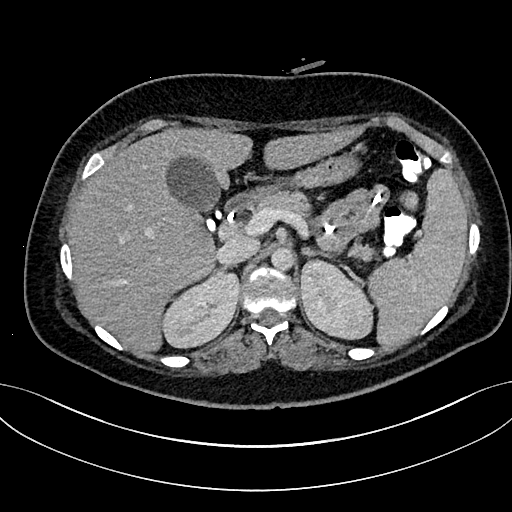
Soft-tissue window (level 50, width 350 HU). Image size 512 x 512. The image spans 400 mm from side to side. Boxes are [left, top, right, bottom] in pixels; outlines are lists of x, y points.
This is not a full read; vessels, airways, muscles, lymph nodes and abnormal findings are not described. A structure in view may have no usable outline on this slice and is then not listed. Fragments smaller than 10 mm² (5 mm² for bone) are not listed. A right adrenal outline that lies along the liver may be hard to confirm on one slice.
Axial CT image, 15 y, male, with contrast.
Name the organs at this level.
Liver, right kidney, gallbladder, large bowel, duodenum, stomach, pancreas, vertebral canal, left adrenal, left kidney, small bowel and spleen.
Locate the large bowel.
Outline 215,209 221,211 222,218 217,219 215,221 217,227 216,231 215,233 211,233 205,223 205,218 209,213; outline 393,203 397,203 400,205 416,220 416,224 401,238 401,244 397,247 394,256 386,259 381,255 380,252 380,248 384,242 383,211 386,206; outline 398,139 406,139 411,141 419,152 427,156 431,160 431,165 415,182 407,181 403,177 403,165 396,159 394,155 394,143.
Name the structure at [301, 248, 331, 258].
Left adrenal.
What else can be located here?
Liver: outline 188,128 243,135 251,139 252,148 242,163 226,171 229,178 227,189 221,185 214,163 203,155 176,153 166,162 163,188 175,203 201,219 213,242 215,264 205,277 183,287 167,301 161,313 159,348 154,352 141,351 104,327 84,302 70,251 72,214 88,181 123,150 146,137; outline 357,127 364,127 365,130 350,142 316,160 282,170 269,169 264,163 266,146 273,139 320,134
Right kidney: outline 217,271 234,273 239,282 236,306 230,321 215,337 203,344 191,348 172,346 163,331 163,317 166,311 183,293 204,283
Gallbladder: outline 178,155 199,156 212,164 220,187 220,195 215,205 209,211 205,213 191,211 178,203 167,191 164,182 165,170 170,160
Duodenum: outline 239,192 244,192 249,196 249,206 243,217 236,225 226,225 223,220 224,206 232,196
Stomach: outline 345,152 356,154 362,162 360,170 352,178 340,183 318,187 283,189 270,193 255,202 251,200 248,193 250,190 275,184 322,160
Pancreas: outline 283,191 295,191 303,194 307,198 312,208 311,213 308,216 304,216 295,210 278,209 271,205 268,205 261,209 257,208 257,203 260,200 272,194; outline 354,243 359,243 362,246 369,245 370,247 375,248 377,254 381,259 362,261 353,256 348,256 348,251
Vertebral canal: outline 265,309 273,309 278,314 279,319 274,325 266,326 259,322 259,315
Left kidney: outline 313,259 330,264 350,279 364,294 371,308 373,320 371,329 364,337 358,339 336,337 322,331 309,320 302,300 301,276 305,264
Small bowel: outline 376,183 389,189 389,197 378,214 379,226 358,234 348,241 346,247 340,251 322,250 309,228 308,219 322,211 335,199 344,197 358,188 370,190; outline 403,189 412,190 417,194 418,206 415,211 409,211 405,209 400,203 399,196
Spleen: outline 442,168 451,171 466,214 466,242 459,278 448,299 422,328 402,343 381,345 376,337 379,311 368,293 368,277 385,262 403,256 415,247 423,235 428,178 432,172
Bone: outline 64,245 68,247 70,253 70,277 68,277 65,273 60,260 60,253; outline 95,154 99,155 103,163 92,173 84,177 84,170 90,159; outline 96,326 99,326 112,336 120,345 121,349 103,340 97,334 95,329; outline 174,356 182,356 186,358 188,361 184,365 179,367 166,365 162,361 163,358; outline 272,298 276,299 280,303 285,300 290,301 293,299 294,305 285,311 279,311 271,306 265,306 261,310 254,312 246,307 245,302 247,299 250,303 257,302 261,299 265,300; outline 260,268 265,268 266,269 270,269 271,270 272,269 273,270 275,270 279,272 283,276 283,277 282,278 281,277 278,277 275,275 272,275 270,273 270,271 268,269 267,270 267,273 265,275 258,275 255,279 253,279 252,280 250,279 250,277 252,273 256,270 258,270; outline 285,321 288,324 287,327 283,330 277,331 274,334 270,344 267,342 266,337 263,333 253,329 251,326 254,323 269,329; outline 355,348 369,349 373,353 369,357 363,359 354,359 349,354 349,352 350,350; outline 444,306 447,308 447,311 443,318 434,326 422,333 422,331 429,321; [441, 154, 447, 161]; outline 473,225 476,226 479,233 479,241 476,249 471,253 469,247 469,234 470,229
Body surface (skin): outline 304,67 377,74 405,82 445,107 476,140 493,171 510,219 510,307 496,330 483,341 381,389 322,405 265,410 215,409 154,397 109,381 48,349 34,332 26,313 24,264 30,227 46,179 71,134 107,101 149,80 182,74 279,76